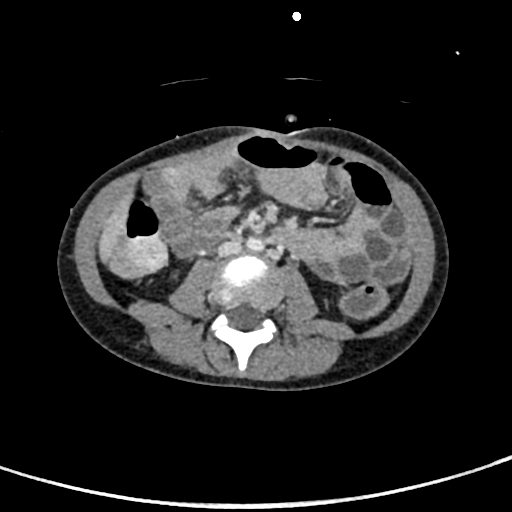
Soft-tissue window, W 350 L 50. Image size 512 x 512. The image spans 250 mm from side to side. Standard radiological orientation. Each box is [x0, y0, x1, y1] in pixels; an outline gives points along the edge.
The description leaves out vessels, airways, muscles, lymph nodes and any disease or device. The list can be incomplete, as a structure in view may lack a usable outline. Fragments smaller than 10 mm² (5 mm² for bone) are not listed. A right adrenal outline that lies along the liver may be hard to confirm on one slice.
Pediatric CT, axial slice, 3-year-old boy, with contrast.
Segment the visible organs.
Liver at outline 134,184 135,188 128,199 125,218 120,234 108,259 104,263 100,257 99,252 99,239 104,224 116,199 127,187. Small intestine at outline 237,138 234,145 237,155 261,170 303,169 316,162 323,163 332,156 355,158 379,170 388,180 407,223 390,259 370,267 365,278 355,284 324,280 304,260 282,246 271,230 275,226 336,226 352,212 348,194 342,190 331,195 318,209 300,209 267,194 247,167 228,169 223,175 227,187 213,199 208,199 196,188 189,192 186,203 193,212 230,205 239,206 241,211 225,228 228,237 219,243 214,255 179,259 164,240 162,220 143,191 141,176 156,166 199,158 219,144. Large intestine at outline 134,196 145,199 159,217 162,238 167,247 167,260 161,268 152,273 123,278 114,274 108,268 107,263 120,239 129,201; [236, 134, 317, 168]; outline 402,238 406,238 409,243 412,253 411,264 405,279 388,289 389,301 387,305 369,319 355,319 342,313 337,303 340,295 363,285 372,269 388,263. Right kidney: [169, 268, 180, 280]. Bones at outline 220,316 223,316 226,319 227,325 230,328 244,333 259,330 266,321 270,321 274,326 271,338 268,341 260,343 253,348 243,368 241,368 238,364 238,358 234,349 228,343 218,337 213,328 214,322; [224, 256, 265, 285]. The skin surface is at outline 214,126 245,126 277,135 313,126 341,128 386,150 423,185 445,229 449,267 443,296 435,314 423,332 398,357 356,379 316,389 266,391 221,387 175,379 135,365 105,349 80,326 66,302 58,277 60,238 76,201 101,174 119,162 171,138.